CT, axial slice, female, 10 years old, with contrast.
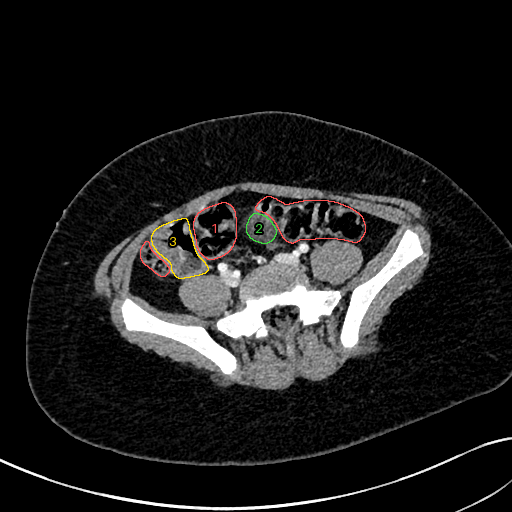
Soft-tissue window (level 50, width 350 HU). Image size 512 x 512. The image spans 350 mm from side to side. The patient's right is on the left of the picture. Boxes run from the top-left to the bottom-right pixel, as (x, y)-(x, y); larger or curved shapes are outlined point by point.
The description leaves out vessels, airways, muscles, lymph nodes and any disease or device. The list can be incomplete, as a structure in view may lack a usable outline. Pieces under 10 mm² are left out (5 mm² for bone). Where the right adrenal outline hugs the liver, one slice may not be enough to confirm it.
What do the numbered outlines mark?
1: large intestine
2: urinary bladder
3: small intestine
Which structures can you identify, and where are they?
[{"structure": "large intestine", "location": ["outline (145, 241) (149, 242) (151, 249) (169, 267) (169, 272) (165, 276) (158, 275) (142, 262) (140, 258) (140, 249)", "outline (221, 202) (230, 204) (235, 211) (236, 238) (233, 246) (227, 253) (214, 259) (207, 259) (199, 252) (196, 246) (193, 221) (198, 212)", "outline (266, 196) (276, 198) (285, 204) (303, 200) (338, 202) (352, 208) (362, 216) (365, 232) (357, 242) (336, 238) (300, 239) (293, 243) (288, 242) (282, 237) (274, 221) (264, 212) (255, 209) (257, 203)"], "area": "28.9 cm²"},
{"structure": "small intestine", "location": ["outline (181, 218) (187, 219) (195, 250) (208, 267) (205, 273) (184, 278) (178, 278) (174, 275) (170, 263) (156, 251) (151, 241) (151, 235) (156, 228)"], "area": "9.8 cm²"},
{"structure": "urinary bladder", "location": ["outline (253, 213) (258, 213) (266, 216) (274, 225) (276, 229) (276, 234) (271, 241) (267, 243) (261, 243) (253, 240) (247, 234) (246, 224) (249, 217)"], "area": "3.4 cm²"},
{"structure": "bones", "location": ["outline (127, 299) (165, 322) (176, 325) (202, 327) (219, 346) (234, 357) (235, 368) (230, 373) (224, 373) (213, 361) (185, 343) (156, 333) (129, 330) (122, 315) (122, 306)", "outline (297, 285) (303, 286) (307, 291) (339, 292) (340, 297) (329, 314) (322, 314) (316, 322) (309, 324) (305, 324) (300, 319) (299, 308) (296, 305) (276, 303) (263, 310) (260, 314) (266, 330) (266, 334) (263, 336) (257, 337) (254, 332) (248, 336) (242, 334) (233, 337) (218, 328) (217, 323) (220, 320) (241, 312) (247, 306) (246, 301) (248, 299) (259, 299) (264, 296) (290, 292)", "outline (407, 230) (417, 236) (422, 253) (394, 274) (378, 291) (361, 319) (357, 341) (351, 347) (346, 347) (340, 337) (353, 291) (382, 269) (395, 252)"]},
{"structure": "skin surface", "location": ["outline (266, 111) (291, 112) (340, 124) (412, 152) (448, 176) (510, 238) (510, 380) (467, 403) (362, 445) (316, 459) (265, 467) (163, 465) (130, 459) (78, 441) (42, 410) (32, 393) (26, 371) (30, 289) (58, 220) (80, 189) (105, 165) (130, 148) (197, 122)"]}]